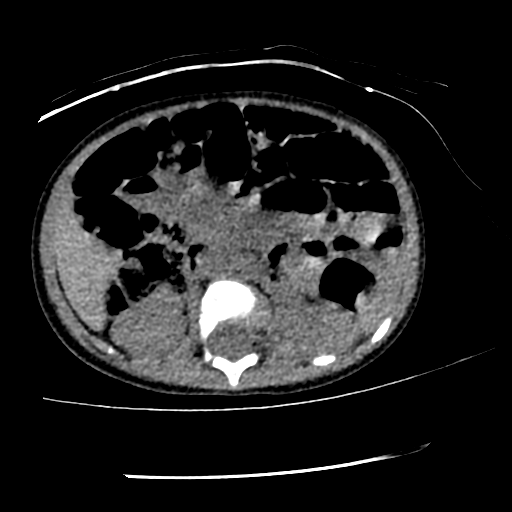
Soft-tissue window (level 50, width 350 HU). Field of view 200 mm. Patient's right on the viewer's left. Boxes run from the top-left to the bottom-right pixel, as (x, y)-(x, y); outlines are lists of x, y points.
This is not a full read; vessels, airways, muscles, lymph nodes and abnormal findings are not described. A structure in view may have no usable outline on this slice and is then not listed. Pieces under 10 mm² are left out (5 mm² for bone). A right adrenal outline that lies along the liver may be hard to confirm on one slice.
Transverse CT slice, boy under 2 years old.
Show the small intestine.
Outline (212, 101) (236, 104) (247, 132) (268, 142) (281, 144) (289, 138) (338, 131) (354, 134) (374, 149) (391, 174) (399, 200) (399, 217) (377, 232) (368, 244) (335, 253) (323, 262) (313, 283) (315, 306) (312, 308) (268, 299) (260, 286) (260, 268) (267, 256) (267, 248) (260, 242) (245, 241) (236, 232) (206, 224) (185, 226) (181, 221) (167, 220) (137, 243) (111, 252) (84, 231) (75, 217) (71, 177) (94, 148) (137, 123).
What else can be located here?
- Liver: outline (66, 191) (69, 193) (71, 210) (77, 226) (113, 259) (103, 295) (105, 324) (101, 332) (93, 331) (75, 311) (58, 277) (56, 223) (59, 205)
- Large intestine: outline (167, 223) (181, 225) (186, 234) (184, 269) (188, 288) (184, 299) (178, 303) (153, 294) (120, 314) (108, 317) (105, 311) (106, 291) (118, 255) (138, 246); outline (244, 104) (267, 105) (315, 114) (344, 126) (351, 131) (338, 129) (316, 134) (293, 135) (282, 141) (273, 141) (250, 131) (241, 112); outline (394, 224) (400, 224) (404, 228) (403, 248) (357, 316) (320, 306) (315, 300) (315, 288) (318, 275) (325, 264) (336, 256) (367, 248) (378, 234)
- Right kidney: outline (149, 298) (159, 298) (172, 304) (183, 316) (184, 332) (176, 347) (168, 353) (156, 357) (138, 358) (113, 344) (109, 330) (119, 317)
- Duodenum: (185, 241)-(209, 280); (249, 245)-(265, 262)
- Pancreas: (195, 226)-(238, 246)
- Spinal canal: outline (229, 322) (239, 322) (244, 324) (252, 331) (256, 339) (254, 348) (236, 360) (230, 360) (218, 355) (214, 349) (213, 344) (213, 336) (216, 329) (220, 325)
- Left kidney: outline (277, 307) (317, 310) (345, 316) (354, 321) (358, 327) (355, 342) (344, 352) (331, 353) (315, 359) (302, 357) (284, 341) (276, 322) (275, 309)
- Spleen: outline (404, 253) (406, 255) (405, 278) (399, 296) (394, 305) (383, 315) (362, 315) (361, 314) (363, 309)
- Bones: outline (222, 280) (234, 281) (248, 288) (254, 297) (253, 305) (244, 315) (239, 314) (219, 320) (212, 330) (204, 337) (201, 333) (199, 321) (202, 313) (202, 299) (210, 285); outline (250, 354) (255, 354) (257, 357) (256, 362) (253, 365) (246, 367) (241, 372) (235, 385) (232, 385) (230, 383) (227, 375) (221, 369) (215, 367) (212, 364) (214, 358) (218, 356) (230, 362) (236, 362); (314, 355)-(334, 365); (372, 318)-(390, 342)
- Skin surface: outline (242, 91) (278, 92) (289, 98) (332, 108) (364, 124) (393, 151) (409, 177) (423, 222) (425, 267) (415, 308) (397, 338) (376, 359) (336, 383) (303, 393) (277, 397) (180, 397) (119, 381) (77, 357) (54, 332) (42, 310) (34, 285) (30, 252) (34, 218) (42, 193) (52, 175) (77, 148) (125, 112) (180, 96)